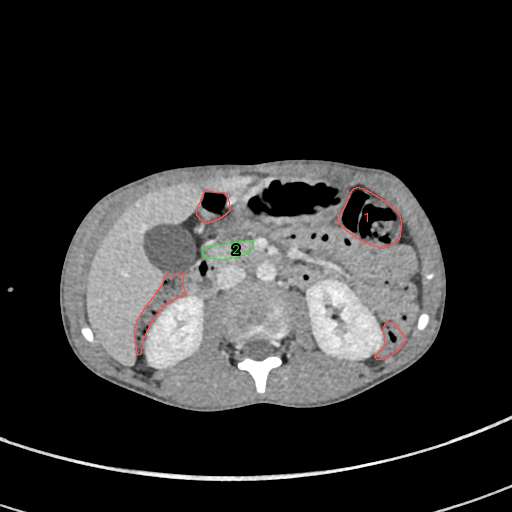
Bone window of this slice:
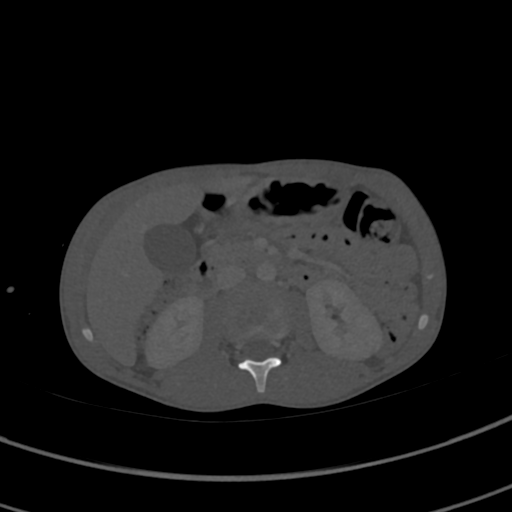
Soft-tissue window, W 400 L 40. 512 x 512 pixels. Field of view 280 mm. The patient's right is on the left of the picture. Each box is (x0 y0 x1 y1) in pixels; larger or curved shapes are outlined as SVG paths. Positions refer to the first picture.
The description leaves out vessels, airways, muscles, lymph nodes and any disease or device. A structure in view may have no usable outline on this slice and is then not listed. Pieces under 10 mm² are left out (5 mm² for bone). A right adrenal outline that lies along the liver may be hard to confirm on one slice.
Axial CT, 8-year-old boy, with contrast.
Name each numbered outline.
1: large intestine
2: pancreas
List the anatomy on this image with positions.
- Spinal canal: outline M258 337L268 339L271 345V351L269 355L262 360L252 359L248 357L245 352V345L247 341L251 338Z
- Liver: outline M238 176L251 178L244 186L233 190L205 189L183 221H158L143 230L140 237L143 257L161 274L162 280L135 319L132 332L134 363L131 367L122 365L98 341L86 312L88 275L101 240L131 203L153 190L194 180Z
- Gallbladder: outline M161 223L176 224L183 227L189 232L194 241L195 256L193 261L185 270L179 273L168 274L158 269L147 259L144 253L142 246L144 234L152 226Z
- Stomach: outline M272 175L331 180L346 189V196L336 215L326 223L266 225L256 219L244 218L223 231L212 230L211 225L226 217L253 184Z
- Pancreas: outline M245 240H252L253 245L251 250L244 255L225 259H214L205 257L202 254L203 249L206 247Z
- Duodenum: outline M255 249L269 255L280 254L296 262L313 266L317 270L319 277L303 291L291 277L279 276L275 266L270 261L260 263L252 274L239 265L228 264L216 274L215 280L218 291L213 296L203 298L186 290L185 275L197 259H234L246 256Z
- Small intestine: outline M330 225L338 226L372 248L388 249L401 242L413 247L418 264L410 281L417 289L419 313L409 333L390 319L380 323L348 283L326 274L330 269L347 276L349 272L346 269L301 249L279 248L264 235L268 230L280 227Z
- Large intestine: outline M183 273V287L186 295L172 300L160 310L151 322L145 334L141 353L137 354L134 339V327L139 315L161 285L165 275L171 276Z; outline M204 191L226 193L230 206L229 211L225 215L219 219L208 223L203 222L196 215V209Z; outline M356 187L371 192L398 212L401 220V229L400 237L395 243L384 248L371 245L350 234L338 223V217L348 195Z; outline M387 322H393L397 325L403 334L405 341L402 346L392 355L383 359H376L374 356L384 346L383 326Z
- Right kidney: outline M187 296H194L203 301L202 339L199 347L191 355L169 367L155 368L150 366L144 356V343L151 326L166 307Z
- Left kidney: outline M325 278L345 283L375 318L382 342L380 348L368 357L360 360L340 359L327 355L318 346L312 331L306 291Z
- Bones: (83 329 92 339); outline M270 357L278 358L280 363L268 372L265 381V387L263 390L260 391L257 389L256 383L251 374L248 371L240 368L239 365L246 359L261 361Z; (418 315 427 328)
- Skin surface: outline M278 160H328L376 168L392 174L411 191L435 231L445 268L443 315L427 350L408 367L374 387L320 407L263 403L221 411H191L136 393L91 371L71 347L60 311V278L66 252L90 209L113 190L163 170L204 164L252 165Z